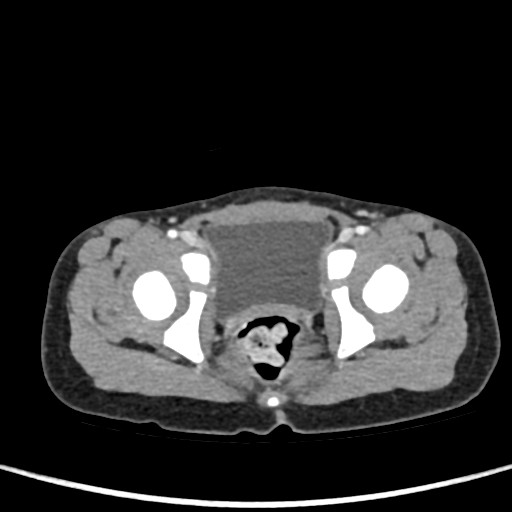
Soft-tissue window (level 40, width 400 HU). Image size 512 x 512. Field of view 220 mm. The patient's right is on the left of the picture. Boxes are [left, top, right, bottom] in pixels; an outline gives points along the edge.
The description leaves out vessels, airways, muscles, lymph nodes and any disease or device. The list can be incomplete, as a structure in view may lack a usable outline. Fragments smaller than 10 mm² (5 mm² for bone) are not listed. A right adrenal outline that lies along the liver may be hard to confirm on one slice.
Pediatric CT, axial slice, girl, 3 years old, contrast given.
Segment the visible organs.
Urinary bladder: outline 294,219 326,219 333,227 331,241 323,254 320,310 310,314 288,305 264,304 251,307 226,323 218,323 212,309 214,258 204,241 202,229 215,222; about 19.5 cm² on this slice
Rectum: outline 263,312 290,314 299,319 304,328 299,362 280,384 270,388 260,385 250,375 233,338 234,331 246,318; about 7.6 cm² on this slice
Right proximal femur: [133, 271, 175, 320]; about 3.0 cm² on this slice
Left proximal femur: [362, 264, 408, 312]; about 3.1 cm² on this slice
Other bones: outline 194,292 200,292 205,298 197,328 197,335 202,356 197,361 194,361 173,349 167,345 164,340 166,331 187,311 190,304 190,296; [182, 254, 209, 283]; [328, 250, 355, 279]; outline 341,287 346,289 349,302 352,307 371,325 373,330 373,338 367,344 345,356 342,356 339,353 342,337 342,324 340,314 333,297 334,291
Outer skin contour: outline 256,186 303,188 403,206 438,218 460,230 473,243 485,267 499,328 497,361 483,388 464,405 429,417 315,435 284,430 259,435 180,433 95,417 61,401 44,374 40,338 50,278 64,249 81,232 113,216